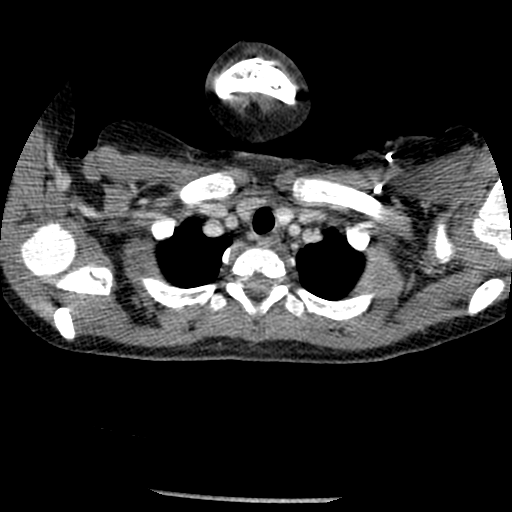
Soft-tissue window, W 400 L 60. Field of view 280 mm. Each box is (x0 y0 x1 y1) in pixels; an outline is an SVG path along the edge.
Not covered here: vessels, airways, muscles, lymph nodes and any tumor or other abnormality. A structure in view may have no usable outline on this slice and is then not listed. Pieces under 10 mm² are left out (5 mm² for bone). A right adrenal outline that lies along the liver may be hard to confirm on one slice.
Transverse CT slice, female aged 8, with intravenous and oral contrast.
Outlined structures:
[{"structure": "vertebral canal", "location": ["outline M254 275H262L269 282V290L261 296H253L246 290V284L248 280Z"]},
{"structure": "right lung", "location": ["outline M191 218L199 225L200 231L207 238H227L230 242L221 254L217 274L212 281L192 287H181L175 284L165 273L158 257V250L164 241L168 240L176 230Z"]},
{"structure": "left lung", "location": ["outline M329 230H332L358 252L362 259L361 269L352 285L336 299H327L309 291L300 280L297 260L301 250L309 244H318L324 240L326 232Z"]},
{"structure": "esophagus", "location": ["(254 233 279 246)"]},
{"structure": "bone", "location": ["outline M49 224H58L61 230H65L70 235L75 246L73 250L74 255L69 264L61 271L51 275H38L26 265L22 256V246L34 236L39 228Z", "outline M63 307L68 308L70 310L69 314L71 317L74 330V335L71 338L65 337L55 324L53 315L57 309Z", "outline M86 266L102 267L106 268L109 271L111 274V285L108 294H82L58 287L57 283L60 280L79 268Z", "outline M146 279L158 280L168 286L180 289L212 285L214 287L213 293L215 295L221 296L225 301V304L218 309H214L211 307L212 299L210 297L202 304L197 302L190 305L185 304L180 308H173L158 301L149 292L144 283V280Z", "(151 221 173 238)", "outline M222 171L226 172L229 177L233 180L235 187L231 193H228L221 198L212 197L202 199L199 201V203H188L180 195L181 190L191 181Z", "outline M252 58H260L273 62L271 66L285 75L295 87L293 103H287L276 97L257 91H233L229 94L232 96L231 98H223L218 95L215 89L216 79L235 64Z", "(223 248 230 262)", "outline M238 281L242 285L241 289L244 295L254 309L252 313H249L243 305L227 290V284L230 282L236 283Z", "outline M253 248L270 250L277 256L283 263V268L285 271V273L280 277L281 279L278 277H269L260 270L259 271L256 269H254L252 273L248 275L245 279H243V275L234 273L232 268L236 260L244 252Z", "outline M274 285H284L287 288V292L278 300L275 301L264 312H262L260 308L269 297Z", "outline M300 290H304L319 298L331 302L343 301L362 295H371L364 310L347 319L337 320L324 315H319L313 311H309L304 303L303 310L299 315H296L290 311L286 307L287 298L289 295H292L300 301L302 299L298 293Z", "outline M301 177L346 186L371 196L379 204L378 208L382 212L379 214L380 217H375L351 207L335 206L337 205L327 202H308L301 199L294 194L293 189L295 180Z", "(348 232 369 250)", "outline M440 226H443V232L447 241L450 244L451 249V253L445 261L437 256L435 249L436 237L438 235V229Z", "outline M491 279L500 280L503 284L502 290L485 307L474 313L470 312L469 306L474 292L481 285Z", "outline M498 181L500 182V188L503 192L505 206L507 209V218L509 221L511 252L510 258L508 259L500 255L498 249L493 244L482 241L477 237L473 229L474 221L480 217L479 210L484 205L492 188Z"]},
{"structure": "body surface (skin)", "location": ["outline M247 40L268 44L286 55L300 71L307 87V116L295 130L274 144L279 153L338 162L401 136L431 135L457 126L478 134L491 156L510 209V299L495 322L446 343L382 361L326 364L239 360L150 361L80 353L48 343L17 317L1 296V211L22 151L49 105L62 94L71 98L75 112L72 145L77 151L87 149L107 126L121 120L152 124L194 146L216 147L223 144L226 137L208 109L206 79L221 54Z"]}]